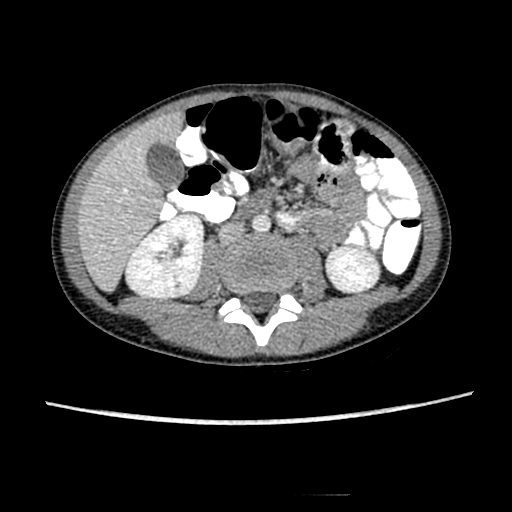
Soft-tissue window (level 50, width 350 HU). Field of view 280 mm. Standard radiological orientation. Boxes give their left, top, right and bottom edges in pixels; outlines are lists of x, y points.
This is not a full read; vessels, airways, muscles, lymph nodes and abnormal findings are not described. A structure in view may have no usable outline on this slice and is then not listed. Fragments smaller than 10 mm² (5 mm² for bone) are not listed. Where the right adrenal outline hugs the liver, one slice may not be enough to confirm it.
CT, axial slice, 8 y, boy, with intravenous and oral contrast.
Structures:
Liver: outline (175, 111) (182, 113) (182, 124) (176, 138) (172, 142) (151, 144) (145, 154) (147, 172) (162, 191) (157, 217) (127, 255) (115, 287) (105, 291) (91, 279) (78, 242) (76, 223) (82, 194) (94, 170) (116, 146) (146, 122). Right kidney: outline (186, 213) (195, 214) (203, 223) (201, 264) (193, 288) (183, 295) (171, 298) (154, 299) (139, 295) (126, 280) (125, 269) (129, 258) (159, 225). The gallbladder is at left=147, top=144, right=184, bottom=188. Large intestine at outline (243, 95) (267, 96) (320, 111) (322, 119) (312, 145) (275, 175) (257, 181) (219, 221) (210, 222) (194, 210) (163, 216) (167, 192) (179, 187) (186, 177) (186, 167) (176, 141) (188, 108); left=383, top=218, right=421, bottom=274. Small intestine at left=241, top=188, right=276, bottom=216; outline (333, 118) (351, 120) (386, 143) (405, 167) (419, 201) (421, 213) (392, 220) (385, 228) (380, 247) (375, 250) (350, 243) (323, 250) (310, 236) (283, 229) (275, 220) (279, 212) (306, 209) (315, 204) (314, 193) (293, 174) (291, 168) (312, 150) (318, 130). The left kidney is at left=324, top=244, right=380, bottom=293. The bones are at outline (286, 294) (290, 295) (302, 309) (298, 313) (293, 313) (297, 317) (295, 320) (279, 323) (273, 329) (264, 345) (258, 345) (255, 336) (246, 325) (242, 323) (226, 322) (224, 321) (225, 316) (221, 315) (219, 312) (219, 310) (227, 301) (232, 298) (236, 298) (240, 303) (239, 309) (247, 314) (256, 325) (265, 326) (270, 318) (280, 308) (280, 298). Skin surface: outline (268, 83) (308, 86) (342, 98) (386, 124) (420, 156) (441, 191) (451, 231) (449, 262) (435, 294) (409, 320) (368, 343) (328, 358) (289, 365) (223, 367) (191, 362) (132, 345) (93, 325) (66, 297) (52, 260) (54, 212) (64, 184) (77, 163) (115, 126) (164, 98) (213, 84).